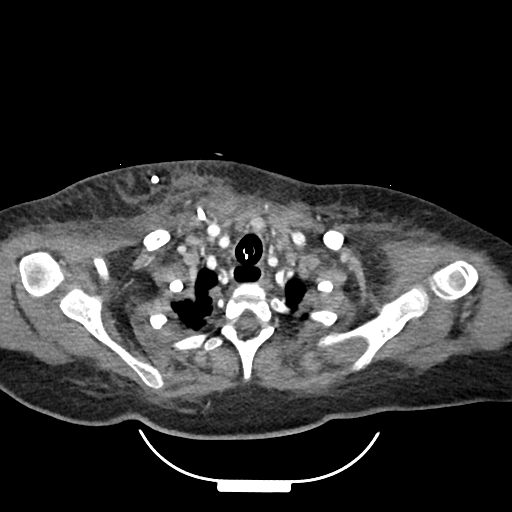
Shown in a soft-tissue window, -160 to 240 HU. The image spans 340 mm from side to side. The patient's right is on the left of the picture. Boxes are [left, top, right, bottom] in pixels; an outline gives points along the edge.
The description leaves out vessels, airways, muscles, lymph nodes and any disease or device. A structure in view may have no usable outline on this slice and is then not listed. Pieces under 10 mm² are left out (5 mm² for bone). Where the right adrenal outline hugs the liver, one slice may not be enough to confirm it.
CT, axial slice, 13 y, male, contrast given.
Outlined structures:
Spinal canal: [237, 316, 257, 334]
Right lung: outline 204,269 211,271 215,275 216,282 206,291 206,294 210,299 209,305 211,310 202,318 203,324 195,329 187,325 181,319 174,309 173,305 187,300 193,302 196,299 196,293 198,290 198,274 201,270
Left lung: [285, 279, 305, 307]
Esophagus: [231, 264, 263, 284]
Skeleton: [19, 252, 63, 296]; outline 74,289 78,289 100,302 100,320 108,337 138,362 155,369 162,382 160,386 151,387 147,384 137,371 116,351 98,339 82,323 64,313 60,307 61,301; [94, 258, 107, 276]; [144, 229, 169, 250]; [150, 314, 166, 328]; [169, 279, 182, 291]; [176, 335, 204, 349]; [205, 339, 221, 349]; outline 225,325 230,325 235,330 237,339 242,342 246,342 248,340 256,338 260,332 267,327 273,328 272,333 257,347 251,361 251,368 249,376 247,378 244,376 244,367 239,350 236,345 222,332 222,328; [226, 284, 270, 321]; [271, 298, 286, 311]; [312, 311, 336, 325]; [318, 281, 332, 292]; outline 415,288 425,295 424,304 421,308 422,313 408,319 401,329 386,340 370,359 360,367 357,367 355,364 370,345 366,337 352,335 327,344 322,342 328,336 337,336 351,332 374,320 380,315 387,304; [323, 231, 343, 249]; [433, 261, 477, 299]
Outer skin contour: outline 205,158 235,160 311,182 389,188 436,204 509,240 510,401 478,401 431,409 384,411 334,419 305,431 276,437 194,439 156,431 132,421 110,425 72,423 36,411 2,392 1,209 42,198 84,178 110,170